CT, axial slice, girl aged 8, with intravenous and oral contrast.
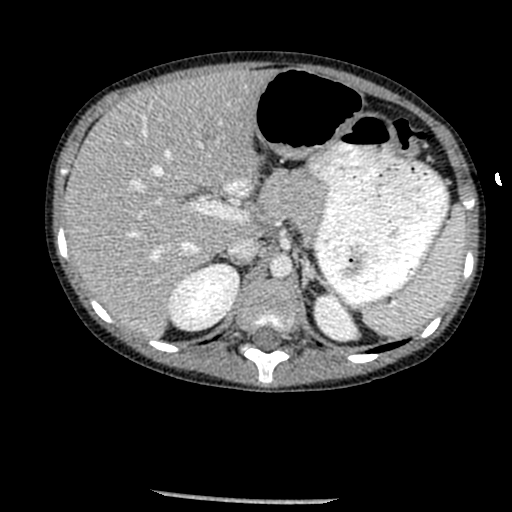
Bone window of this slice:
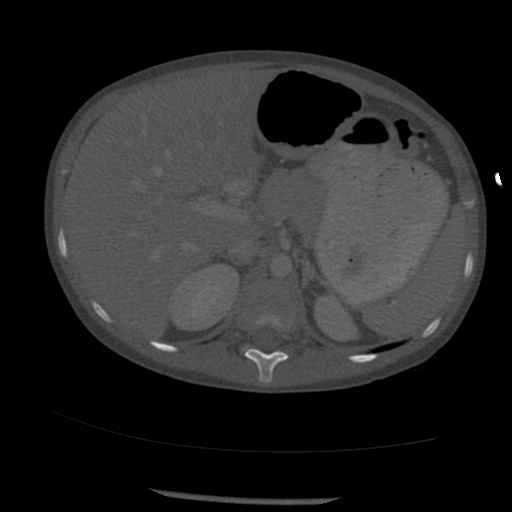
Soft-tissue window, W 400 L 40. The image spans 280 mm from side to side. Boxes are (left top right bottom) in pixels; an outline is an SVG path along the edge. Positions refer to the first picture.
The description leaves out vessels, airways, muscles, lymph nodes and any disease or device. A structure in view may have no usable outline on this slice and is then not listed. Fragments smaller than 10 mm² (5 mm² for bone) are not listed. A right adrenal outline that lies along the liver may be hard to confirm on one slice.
Structures:
Liver at outline M274 69L255 104L253 151L261 180L247 221L214 255L174 283L167 299L166 324L158 337H146L130 331L89 291L70 251L66 193L84 140L116 102L134 93L211 74Z. Right kidney at outline M215 263L231 266L239 276V284L233 301L226 312L208 327L196 331L180 327L168 313V304L174 286L196 270Z. Spinal canal at (253 327 279 350). The pancreas is at outline M278 174L304 175L323 186L324 202L313 235L307 236L293 217L282 219L272 229H263L257 223L254 213L257 196L264 184Z. Stomach at outline M292 68L356 87L362 95L363 109L385 118L392 125L398 151L434 168L447 189V215L419 267L399 289L363 304L344 299L332 288L314 254L328 186L311 172L304 158L297 161L283 158L256 126L257 106L264 88L277 74Z. The left adrenal gland is at outline M303 257H305L309 261L318 276L328 285L327 287L323 286L315 280H310L305 287L302 285V270L299 262Z. The left kidney is at (314 295 361 341). The spleen is at outline M455 204H460L464 210L465 238L461 268L451 294L439 311L414 331L398 337L381 335L363 320L365 309L392 296L412 279L427 259Z. The large intestine is at (394 117 424 155). The skeleton is at (58 229 67 256); (92 301 111 321); (150 340 177 352); outline M249 348L257 349L265 354H270L279 351L285 353L288 357L287 359L278 362L274 366L271 372V381L265 382L259 379V371L256 363L244 355L245 349Z; (349 354 376 363); (422 318 439 337); (464 199 473 208); (464 255 473 276). Outer skin contour at outline M240 50L311 54L377 72L421 98L447 121L465 145L479 178L485 206L483 268L475 294L459 325L435 352L421 362L380 379L339 389L258 392L214 387L170 377L127 359L101 342L73 309L50 259L44 217L48 171L65 128L91 97L118 80L173 60Z.